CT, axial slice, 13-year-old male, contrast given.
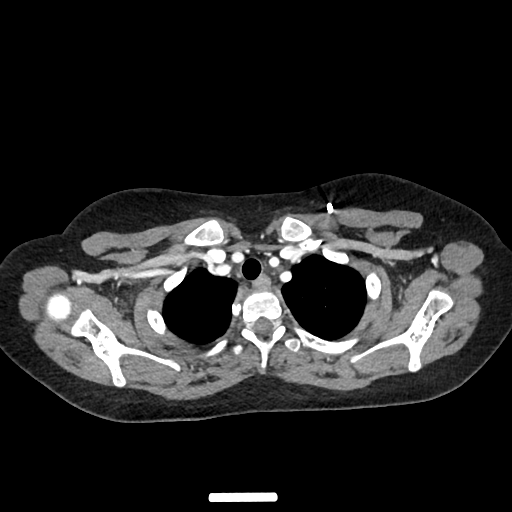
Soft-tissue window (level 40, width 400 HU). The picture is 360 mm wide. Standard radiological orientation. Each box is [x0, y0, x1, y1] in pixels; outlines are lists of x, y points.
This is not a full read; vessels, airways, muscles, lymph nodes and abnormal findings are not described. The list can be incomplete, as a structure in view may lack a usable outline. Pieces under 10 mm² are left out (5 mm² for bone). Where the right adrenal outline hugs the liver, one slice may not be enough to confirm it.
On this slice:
| Organ or tissue | Where |
|---|---|
| Right lung | outline 197,266 204,267 214,275 240,281 231,305 229,327 222,336 203,347 190,345 176,337 168,329 161,312 165,296 |
| Esophagus | [251, 273, 270, 288] |
| Spinal canal | [254, 317, 272, 335] |
| Left lung | outline 310,256 320,256 334,264 346,266 355,271 363,281 365,302 361,314 357,322 338,337 328,339 303,327 282,294 283,286 293,277 293,268 |
| Bones | [48, 296, 69, 318]; outline 86,310 89,310 98,321 106,326 116,340 122,345 164,360 170,360 179,368 175,369 144,355 123,353 118,358 118,362 125,383 123,385 115,384 109,367 96,355 91,342 83,335 74,335 72,333 72,327 80,315; [147, 310, 164, 333]; outline 184,268 185,274 182,280 171,289 166,290 164,287 165,281 170,276; [185, 220, 223, 245]; [208, 341, 225, 354]; [232, 304, 241, 314]; [235, 346, 240, 353]; outline 278,326 283,326 285,329 282,335 267,350 265,364 264,366 262,366 262,352 260,348 252,341 244,337 242,335 242,331 244,329 248,329 254,334 258,340 268,344 272,340 273,333; [243, 292, 281, 322]; [281, 217, 311, 241]; outline 297,329 303,330 312,336 327,342 343,342 348,340 355,340 355,342 342,352 328,353 320,351 300,341 299,349 297,351 293,351 287,347 286,342 291,339 300,339 296,331; outline 324,248 327,248 333,252 345,254 348,259 347,261 341,263 327,258 323,254; outline 432,291 446,294 451,299 452,303 434,322 432,331 419,353 420,365 417,369 411,370 408,367 410,352 404,343 395,343 380,347 363,355 355,361 352,361 353,357 404,333 410,327 416,314; [366, 273, 380, 298] |
| Skin surface | outline 364,173 396,176 467,206 485,219 510,247 510,334 475,373 443,395 416,403 380,407 256,411 191,421 128,423 98,417 75,407 1,352 1,258 25,242 60,232 100,198 136,188 222,196 295,192 |